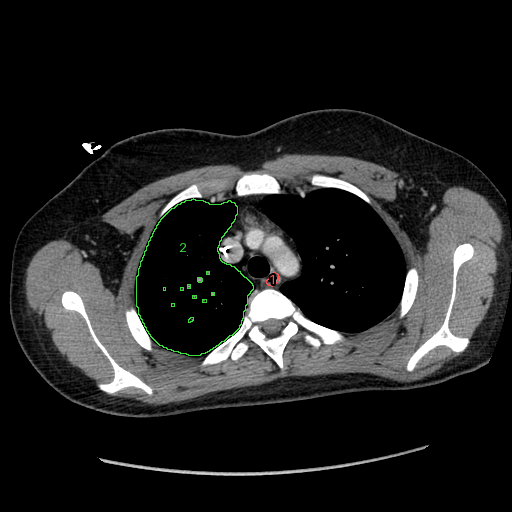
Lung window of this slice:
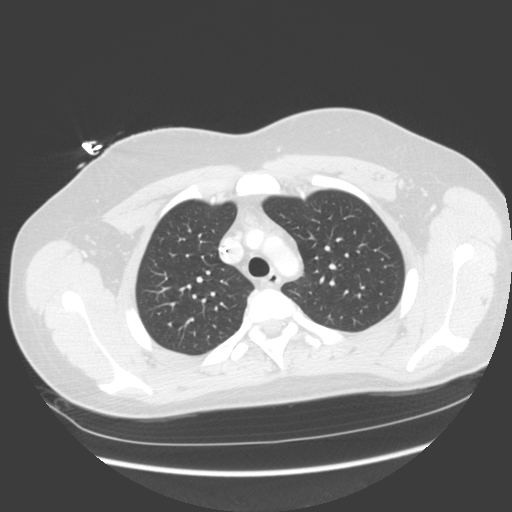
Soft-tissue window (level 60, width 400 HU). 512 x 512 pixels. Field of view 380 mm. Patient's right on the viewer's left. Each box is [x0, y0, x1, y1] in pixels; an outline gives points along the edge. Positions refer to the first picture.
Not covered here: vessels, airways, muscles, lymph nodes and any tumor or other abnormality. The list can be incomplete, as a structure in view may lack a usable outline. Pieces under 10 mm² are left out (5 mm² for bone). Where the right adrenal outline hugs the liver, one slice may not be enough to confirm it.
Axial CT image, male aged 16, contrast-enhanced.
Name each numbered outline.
1: esophagus
2: right lung
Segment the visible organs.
Spinal canal at [263, 318, 280, 333]. The right lung is at outline 193,198 210,204 228,200 235,203 237,214 217,250 223,262 234,266 253,285 239,328 200,355 188,355 159,345 146,330 136,306 136,276 156,225 171,208. Left lung at outline 330,188 348,192 371,208 395,239 405,265 403,288 397,304 380,321 361,331 341,331 313,321 280,290 284,283 297,279 303,273 304,265 294,239 262,208 262,201 269,196 303,199 317,190. Esophagus at [266, 272, 279, 286]. Bones: outline 67,291 72,291 80,297 87,318 89,320 89,324 98,341 105,348 109,356 121,368 128,371 149,387 151,389 151,393 148,393 140,387 135,386 127,386 113,392 106,391 100,387 102,384 109,384 113,381 115,376 113,366 109,358 95,342 85,318 79,312 75,310 68,310 62,305 62,296; outline 132,311 136,313 147,334 149,340 149,349 141,346 136,341 130,331 127,323 126,314; outline 194,185 197,188 197,191 200,194 200,196 192,196 182,199 173,204 164,212 162,212 174,198; outline 265,290 278,292 291,303 295,312 310,322 333,330 336,332 337,338 332,343 325,343 320,334 302,325 292,314 282,318 270,317 261,321 253,321 235,343 232,348 233,351 241,343 247,347 239,357 232,359 232,353 230,352 221,361 204,363 206,358 216,348 240,330 245,318 250,321 252,320 249,315 251,302 259,293; [237, 174, 278, 194]; outline 290,322 294,323 297,326 297,331 289,338 283,349 282,366 280,367 276,361 250,337 249,333 252,328 256,326 258,330 264,335 264,340 268,341 281,337 283,335 283,330; [307, 336, 319, 346]; outline 315,176 333,178 346,182 362,192 367,197 367,200 347,189 334,186 318,185 313,183 312,179; [402, 270, 418, 315]; outline 467,243 473,248 474,252 473,255 468,260 463,262 458,268 455,276 455,295 448,319 448,329 450,333 456,337 466,338 467,343 465,347 460,351 455,351 444,344 437,345 426,352 410,370 407,367 410,358 443,325 448,308 450,306 454,286 453,254 460,245. Skin surface at outline 334,108 372,114 461,155 474,164 501,194 510,218 510,293 493,349 483,365 440,383 411,389 352,391 157,417 113,415 84,407 64,397 38,373 18,342 10,314 14,247 27,221 98,152 131,136 155,130 185,128 220,134 248,134 297,114.